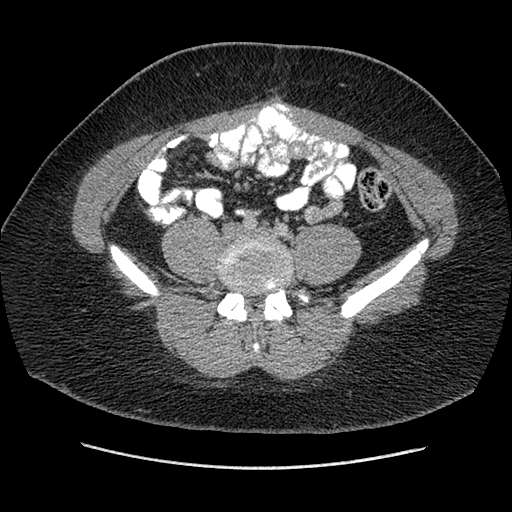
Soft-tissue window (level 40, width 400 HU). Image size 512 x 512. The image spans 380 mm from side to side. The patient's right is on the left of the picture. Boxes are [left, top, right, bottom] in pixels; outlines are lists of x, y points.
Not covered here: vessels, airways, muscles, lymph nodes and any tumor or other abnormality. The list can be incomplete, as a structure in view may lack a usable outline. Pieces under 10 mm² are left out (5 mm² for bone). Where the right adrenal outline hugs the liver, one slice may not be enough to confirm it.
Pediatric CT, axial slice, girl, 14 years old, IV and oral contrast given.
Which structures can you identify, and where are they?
Small intestine at outline 269,103 284,107 305,131 349,148 348,156 355,165 355,176 342,204 314,214 304,209 280,209 275,202 299,183 303,161 293,159 283,175 266,179 253,167 217,167 208,159 203,143 190,138 169,154 161,189 166,193 185,188 214,189 223,198 223,214 216,217 192,208 168,224 157,222 136,189 141,172 156,152 181,136 234,128. The large intestine is at [356, 168, 393, 211]. Bones: outline 113,247 116,247 147,277 154,285 156,292 155,294 144,291 119,268 111,253 111,249; [217, 293, 246, 321]; [254, 344, 258, 349]; [264, 290, 291, 320]; [268, 283, 274, 287]; [301, 295, 307, 301]; outline 424,240 427,241 427,247 419,255 420,258 418,261 397,283 373,298 353,315 346,317 342,314 342,306 347,301 349,296 353,295 386,274. The skin surface is at outline 216,42 327,46 380,60 425,88 490,161 499,179 510,219 510,293 491,354 476,384 465,397 414,421 347,433 223,433 165,427 111,415 72,399 30,373 14,338 1,292 1,225 46,157 120,85 160,58.